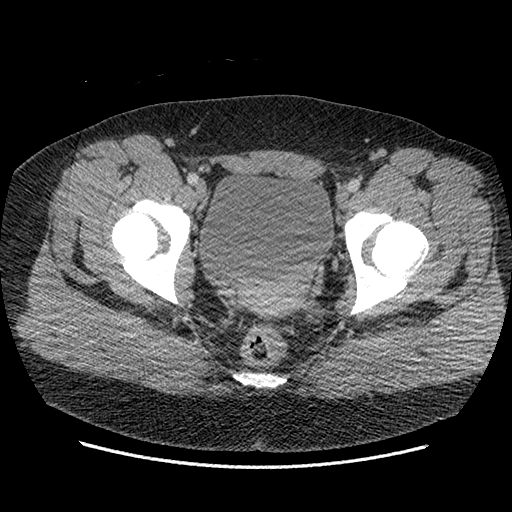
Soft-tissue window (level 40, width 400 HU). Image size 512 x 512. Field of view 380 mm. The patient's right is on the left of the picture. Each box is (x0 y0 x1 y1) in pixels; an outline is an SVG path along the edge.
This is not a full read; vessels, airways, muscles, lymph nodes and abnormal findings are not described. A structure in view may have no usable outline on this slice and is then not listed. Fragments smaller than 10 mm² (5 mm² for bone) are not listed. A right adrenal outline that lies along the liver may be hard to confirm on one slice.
Pediatric CT, axial slice, 14 y, girl, IV and oral contrast given.
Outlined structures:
- Right femoral head: (111 213 158 260)
- Urinary bladder: outline M231 176H264L324 188L331 211L332 235L328 247L311 259L285 263L248 275L224 277L207 273L201 257L202 229L218 183L222 178Z
- Uterus and cervix: outline M308 266L312 267L309 289L301 302L285 314L277 316L258 315L240 305L232 297V285L241 278L275 275Z
- Rectum: (240 323 285 368)
- Left femoral head: (372 221 428 278)
- Other bones: outline M144 199L159 204L177 206L190 221L188 237L174 272L173 283L176 303L136 281L124 269L122 263L124 259L129 261L152 259L158 254L165 255L169 251L171 237L161 223L149 214L136 213L132 210L136 202Z; (234 374 285 387); outline M371 210V213H386L392 220L384 226L382 224L377 226L362 242V261L365 265L372 266L376 271H380L389 278H404L406 285L391 297L374 304L370 309L352 313L357 285L354 267L346 244L345 225L359 212H369Z
- Skin surface: outline M265 94L307 96L407 118L482 151L492 161L510 218V293L491 355L466 400L450 417L405 435L349 449L300 455L239 451L205 453L155 445L106 431L50 405L20 354L1 293V218L19 166L44 147L66 136L136 108L165 102Z